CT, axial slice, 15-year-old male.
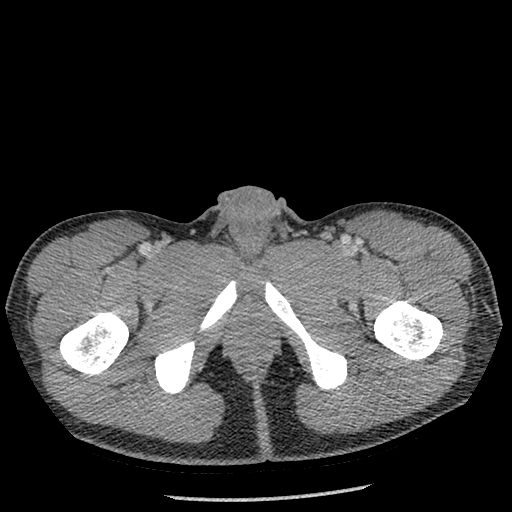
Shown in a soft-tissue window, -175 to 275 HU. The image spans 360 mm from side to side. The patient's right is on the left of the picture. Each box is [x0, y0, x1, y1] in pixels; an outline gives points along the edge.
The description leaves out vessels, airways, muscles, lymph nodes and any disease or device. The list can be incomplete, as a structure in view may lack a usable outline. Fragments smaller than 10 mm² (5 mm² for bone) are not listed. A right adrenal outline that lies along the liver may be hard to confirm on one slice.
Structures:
[{"structure": "upper right femur", "location": ["outline 101,313 112,314 124,323 128,331 127,341 115,359 105,369 93,373 83,372 74,368 65,360 60,350 60,341 64,335"]},
{"structure": "prostate gland", "location": ["outline 245,299 258,300 262,304 264,309 264,315 261,319 249,322 244,321 238,317 237,307 239,303"]},
{"structure": "rectum", "location": ["outline 249,324 255,324 259,326 263,335 263,341 261,346 254,351 250,351 245,348 240,340 241,331"]},
{"structure": "upper left femur", "location": ["outline 398,301 434,316 441,325 439,342 425,357 413,359 401,355 383,344 375,335 374,324 376,319 383,311"]},
{"structure": "remaining bones", "location": ["outline 187,342 193,343 193,353 187,381 179,391 170,393 162,388 156,378 156,358 163,352 171,350", "outline 232,281 235,283 234,302 222,314 219,319 211,325 204,327 202,325 204,317 213,305 218,295", "outline 267,283 271,284 287,300 297,319 318,345 341,355 345,359 347,374 342,383 329,389 322,388 318,385 314,378 310,359 302,339 272,310 267,302"]},
{"structure": "body surface (skin)", "location": ["outline 244,186 267,190 297,214 310,220 354,204 395,202 437,212 465,231 488,265 500,316 495,344 469,396 456,408 398,439 348,455 309,461 272,461 236,467 169,465 111,453 75,436 36,386 10,326 6,306 8,291 25,252 42,233 69,218 109,210 133,210 185,222 205,211 224,192"]}]